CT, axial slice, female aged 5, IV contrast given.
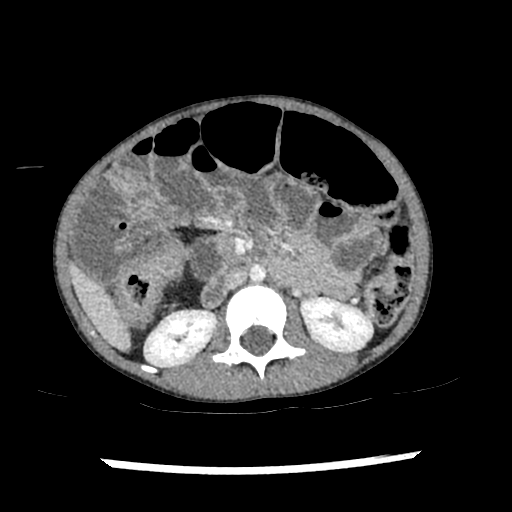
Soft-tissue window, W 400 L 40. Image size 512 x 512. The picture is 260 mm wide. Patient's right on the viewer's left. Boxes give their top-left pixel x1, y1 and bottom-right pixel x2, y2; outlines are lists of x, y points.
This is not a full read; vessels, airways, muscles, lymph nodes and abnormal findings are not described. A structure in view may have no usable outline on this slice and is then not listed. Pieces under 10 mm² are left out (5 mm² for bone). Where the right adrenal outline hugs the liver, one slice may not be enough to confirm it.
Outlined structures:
- Vertebral canal: outline [253, 326, 263, 327, 271, 337, 270, 347, 266, 352, 261, 355, 255, 355, 249, 352, 244, 346, 244, 334, 249, 328]
- Liver: outline [69, 262, 72, 262, 103, 289, 115, 304, 129, 331, 130, 346, 127, 351, 122, 351, 108, 342, 89, 319, 72, 285]
- Duodenum: outline [255, 245, 262, 245, 269, 250, 269, 259, 267, 263, 264, 265, 255, 262, 246, 270, 234, 272, 228, 279, 227, 291, 221, 302, 211, 309, 205, 309, 200, 302, 200, 297, 210, 279, 229, 261]
- Small bowel: outline [185, 116, 196, 119, 201, 145, 221, 166, 254, 178, 278, 170, 370, 223, 381, 233, 387, 251, 366, 264, 363, 282, 350, 297, 323, 293, 307, 296, 298, 288, 278, 286, 271, 272, 271, 248, 242, 236, 234, 238, 233, 255, 200, 282, 188, 260, 190, 245, 195, 240, 221, 232, 196, 225, 182, 225, 172, 237, 153, 250, 121, 260, 109, 289, 71, 258, 68, 252, 70, 236, 84, 201, 101, 173, 131, 145] with a hole [203, 214, 230, 219, 235, 225, 231, 228, 212, 226, 199, 219] with a hole [271, 227, 296, 249, 294, 254, 272, 241, 268, 232]
- Large bowel: outline [172, 239, 178, 240, 185, 246, 183, 274, 167, 283, 150, 324, 139, 328, 131, 327, 122, 314, 115, 295, 115, 283, 122, 263, 146, 256]; outline [237, 100, 270, 102, 334, 121, 356, 134, 388, 169, 407, 217, 413, 247, 411, 294, 391, 326, 385, 329, 378, 327, 372, 321, 364, 299, 365, 287, 384, 268, 388, 258, 388, 242, 378, 226, 279, 167, 273, 166, 261, 175, 249, 175, 224, 165, 206, 148, 200, 133, 202, 116, 212, 108]
- Right kidney: outline [187, 309, 204, 310, 214, 314, 216, 325, 209, 340, 192, 360, 182, 365, 160, 367, 149, 363, 143, 352, 148, 335, 163, 318, 174, 312]
- Left kidney: outline [319, 296, 333, 298, 348, 304, 366, 316, 373, 328, 373, 335, 363, 348, 350, 353, 341, 353, 312, 339, 300, 310, 300, 303, 302, 300]
- Bone: outline [255, 285, 270, 288, 281, 298, 286, 312, 282, 337, 292, 347, 305, 351, 292, 358, 285, 356, 269, 360, 264, 367, 262, 378, 249, 362, 227, 364, 213, 359, 213, 356, 223, 353, 231, 342, 231, 334, 226, 321, 229, 302, 240, 290] with a hole [253, 323, 266, 326, 278, 337, 270, 350, 259, 357, 246, 351, 238, 341, 241, 333]
- Body surface (skin): outline [260, 95, 297, 100, 326, 109, 379, 141, 395, 158, 416, 189, 427, 217, 432, 246, 429, 293, 417, 324, 402, 344, 378, 364, 340, 385, 299, 397, 235, 404, 197, 403, 162, 393, 120, 373, 85, 344, 72, 325, 56, 286, 54, 233, 60, 211, 73, 187, 114, 146, 192, 105]